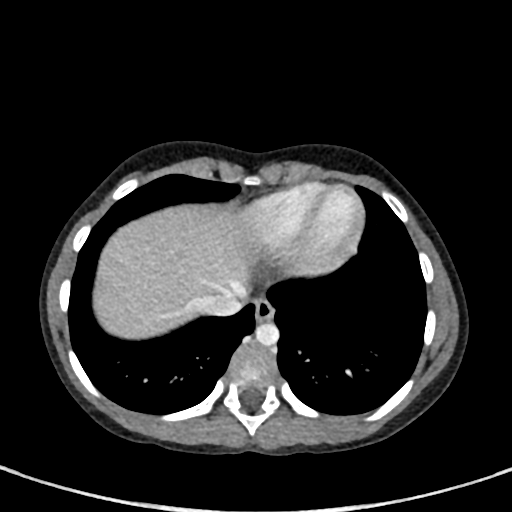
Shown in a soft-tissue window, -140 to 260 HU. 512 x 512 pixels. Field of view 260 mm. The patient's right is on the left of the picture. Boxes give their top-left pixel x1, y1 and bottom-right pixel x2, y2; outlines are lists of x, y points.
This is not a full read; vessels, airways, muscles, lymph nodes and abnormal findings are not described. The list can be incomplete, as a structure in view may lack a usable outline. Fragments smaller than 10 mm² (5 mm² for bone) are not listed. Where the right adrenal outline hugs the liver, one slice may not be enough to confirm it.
Axial CT image, 6-year-old girl, with contrast.
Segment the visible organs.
[{"structure": "spinal canal", "location": ["outline [251, 387, 260, 391, 265, 397, 262, 405, 256, 411, 246, 410, 238, 400, 238, 396, 244, 390]"]},
{"structure": "right lung", "location": ["outline [171, 174, 232, 184, 237, 191, 222, 200, 165, 205, 117, 226, 100, 248, 93, 271, 89, 307, 95, 323, 107, 336, 131, 343, 171, 335, 204, 318, 233, 316, 249, 305, 253, 307, 254, 323, 251, 332, 241, 338, 225, 370, 203, 399, 177, 411, 149, 413, 124, 407, 92, 382, 72, 346, 68, 309, 78, 255, 93, 228, 119, 200]"], "area": "about 43.0 cm² on this slice"},
{"structure": "left lung", "location": ["outline [358, 187, 372, 192, 389, 207, 411, 241, 425, 288, 425, 323, 417, 360, 398, 389, 382, 403, 365, 411, 331, 413, 305, 403, 282, 374, 278, 364, 278, 343, 282, 332, 276, 322, 278, 309, 269, 299, 269, 293, 278, 285, 323, 284, 355, 260, 368, 222, 366, 205] with a hole [362, 362, 371, 370, 363, 379, 359, 364] with a hole [346, 366, 352, 369, 355, 383, 344, 374]"], "area": "about 53.9 cm² on this slice"},
{"structure": "heart", "location": ["outline [313, 180, 350, 185, 363, 205, 363, 227, 353, 256, 322, 275, 294, 275, 271, 263, 241, 207, 255, 198]"], "area": "about 22.6 cm² on this slice"},
{"structure": "esophagus", "location": ["x1=256 y1=297 x2=273 y2=323"]},
{"structure": "liver", "location": ["outline [187, 204, 232, 204, 241, 210, 264, 254, 263, 267, 255, 284, 247, 289, 238, 279, 230, 278, 231, 291, 220, 286, 220, 294, 204, 294, 188, 300, 178, 310, 185, 319, 155, 335, 119, 337, 110, 334, 98, 323, 93, 312, 94, 283, 105, 245, 122, 226, 148, 214]"], "area": "about 41.5 cm² on this slice"},
{"structure": "skeleton", "location": ["x1=59 y1=280 x2=69 y2=311", "outline [71, 351, 75, 355, 91, 385, 96, 391, 97, 395, 90, 392, 76, 375, 69, 359, 69, 353]", "x1=73 y1=226 x2=89 y2=250", "x1=113 y1=180 x2=137 y2=199", "outline [220, 380, 223, 385, 222, 391, 212, 403, 210, 409, 207, 412, 181, 420, 166, 420, 163, 418, 170, 414, 186, 410, 199, 404, 213, 391, 218, 381]", "outline [233, 383, 237, 385, 237, 398, 240, 405, 238, 411, 241, 414, 247, 416, 258, 416, 266, 412, 262, 408, 262, 404, 266, 398, 268, 388, 270, 386, 273, 386, 274, 388, 274, 394, 279, 404, 272, 413, 260, 423, 253, 434, 249, 432, 243, 423, 224, 403, 224, 400, 229, 393, 230, 385]", "outline [285, 383, 287, 384, 293, 395, 300, 402, 317, 413, 316, 416, 312, 417, 303, 415, 298, 413, 293, 408, 282, 394, 282, 386]", "outline [409, 381, 412, 382, 411, 387, 398, 404, 381, 417, 372, 420, 368, 419]", "x1=383 y1=193 x2=407 y2=221", "x1=420 y1=253 x2=433 y2=282", "x1=424 y1=311 x2=435 y2=344"]},
{"structure": "outer skin contour", "location": ["outline [183, 140, 212, 142, 250, 151, 301, 144, 343, 146, 373, 158, 403, 185, 443, 241, 459, 277, 468, 314, 467, 341, 459, 367, 450, 384, 427, 410, 391, 436, 345, 453, 285, 456, 236, 453, 193, 457, 125, 441, 98, 424, 76, 402, 52, 363, 40, 323, 40, 286, 50, 251, 72, 214, 117, 166, 150, 146]"]}]